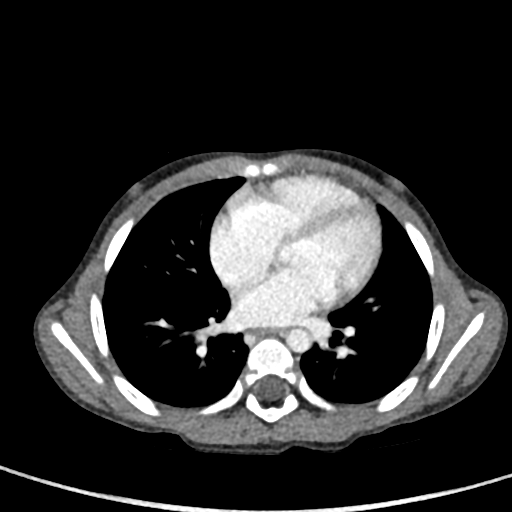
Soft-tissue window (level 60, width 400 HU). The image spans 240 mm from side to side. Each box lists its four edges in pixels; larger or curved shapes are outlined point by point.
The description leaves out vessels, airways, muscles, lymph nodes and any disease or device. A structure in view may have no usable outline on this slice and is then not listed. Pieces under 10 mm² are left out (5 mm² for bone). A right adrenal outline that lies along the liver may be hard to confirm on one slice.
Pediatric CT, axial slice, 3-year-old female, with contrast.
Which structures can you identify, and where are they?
The right lung is at outline (233, 177) (240, 177) (243, 182) (215, 215) (208, 242) (209, 261) (227, 292) (229, 309) (221, 320) (210, 317) (205, 326) (193, 331) (185, 330) (181, 334) (192, 336) (195, 353) (201, 358) (208, 351) (210, 337) (240, 334) (248, 350) (245, 363) (230, 390) (213, 402) (186, 407) (163, 403) (134, 386) (111, 352) (103, 311) (106, 279) (132, 229) (160, 200) (195, 184). The right nipple area is at left=120, top=181, right=148, bottom=206. The heart is at outline (295, 175) (331, 178) (356, 190) (371, 203) (380, 228) (375, 266) (365, 284) (338, 307) (315, 311) (295, 325) (242, 326) (234, 319) (230, 292) (219, 280) (210, 260) (212, 226) (223, 206) (243, 187). Esophagus at left=245, top=328, right=277, bottom=339. Vertebral canal at left=257, top=374, right=284, bottom=400. The left lung is at outline (382, 210) (388, 212) (403, 229) (427, 274) (431, 290) (427, 337) (415, 364) (392, 389) (366, 401) (337, 401) (318, 393) (309, 384) (300, 362) (303, 355) (314, 347) (332, 354) (337, 362) (358, 354) (348, 342) (356, 335) (356, 328) (351, 324) (333, 325) (330, 316) (356, 300) (378, 270) (385, 250). Left nipple area: left=383, top=176, right=408, bottom=203. Bone: outline (54, 323) (58, 323) (63, 328) (76, 347) (101, 378) (101, 382) (96, 381) (80, 361) (55, 336) (51, 328) (52, 324); outline (94, 295) (101, 307) (106, 336) (106, 355) (104, 355) (100, 351) (92, 330) (90, 303) (92, 296); outline (129, 220) (132, 221) (131, 227) (111, 265) (106, 270) (104, 262) (110, 242) (117, 231); outline (115, 376) (124, 379) (149, 399) (157, 411) (157, 414) (152, 415) (145, 413) (130, 402) (118, 389) (114, 381); outline (238, 381) (241, 384) (242, 391) (235, 402) (227, 407) (224, 407) (214, 412) (202, 412) (205, 409) (226, 398) (233, 390); left=244, top=165, right=259, bottom=175; left=246, top=339, right=295, bottom=384; outline (250, 394) (255, 398) (259, 406) (262, 409) (266, 410) (269, 408) (281, 408) (284, 404) (285, 399) (289, 395) (292, 395) (295, 398) (297, 405) (294, 409) (276, 420) (267, 421) (247, 407) (246, 401); left=262, top=164, right=276, bottom=173; outline (302, 377) (305, 380) (305, 383) (311, 392) (323, 402) (328, 404) (331, 407) (330, 409) (311, 402) (303, 395) (299, 387) (299, 382); outline (413, 377) (416, 378) (417, 381) (411, 392) (403, 400) (389, 410) (380, 411) (378, 409) (381, 401) (390, 392) (406, 380); outline (407, 223) (412, 225) (422, 235) (428, 245) (433, 263) (433, 273) (431, 274) (428, 271) (408, 234) (406, 229); outline (438, 305) (441, 305) (444, 311) (443, 327) (435, 351) (428, 359) (427, 341) (430, 324) (434, 310); outline (480, 313) (483, 314) (483, 319) (479, 329) (455, 355) (437, 383) (431, 388) (429, 386) (430, 383) (439, 371) (449, 353) (467, 329) (472, 320). The body surface (skin) is at outline (292, 148) (333, 150) (360, 158) (402, 181) (423, 205) (459, 265) (486, 286) (510, 312) (510, 338) (485, 380) (464, 399) (438, 413) (329, 453) (287, 451) (273, 455) (234, 455) (200, 451) (168, 435) (125, 427) (73, 401) (56, 384) (42, 362) (34, 339) (34, 325) (38, 313) (72, 273) (116, 201) (151, 172) (186, 156) (206, 152) (260, 153).